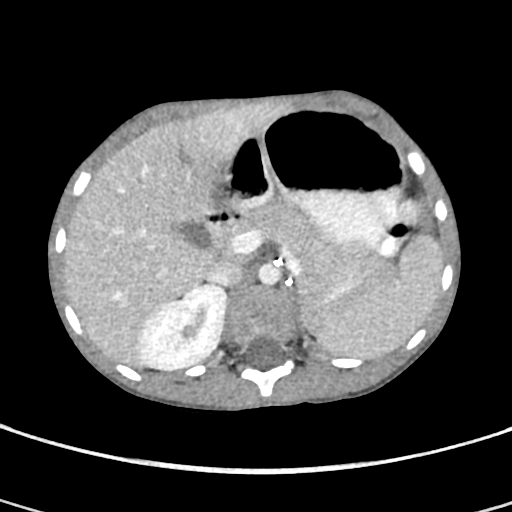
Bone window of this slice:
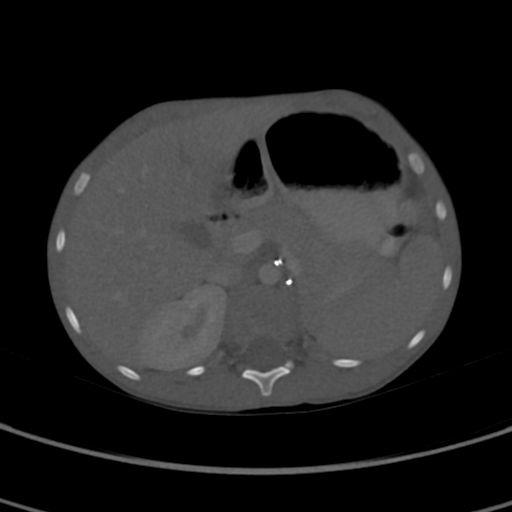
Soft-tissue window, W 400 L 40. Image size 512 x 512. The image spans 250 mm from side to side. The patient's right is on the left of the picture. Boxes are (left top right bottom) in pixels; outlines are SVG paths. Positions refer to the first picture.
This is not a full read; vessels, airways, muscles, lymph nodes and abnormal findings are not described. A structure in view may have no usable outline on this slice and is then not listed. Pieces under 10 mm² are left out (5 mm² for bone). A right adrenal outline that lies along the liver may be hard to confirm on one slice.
Axial CT, male, 5 years old, contrast given.
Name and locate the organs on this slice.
| Label | Position |
|---|---|
| Vertebral canal | (245 335 282 369) |
| Liver | outline M260 101L285 102L290 107L259 131L244 136L233 147L201 220L178 219L169 226L170 231L185 244L211 254L213 263L201 281L146 318L136 342L141 367H131L114 360L100 350L86 333L64 283L66 239L80 199L99 169L144 132L196 114Z |
| Gallbladder | (171 221 213 251) |
| Spleen | outline M422 194L435 218L443 248L440 284L427 317L404 342L379 357L350 358L327 352L317 342L324 323L374 290L397 280L402 251L419 227V198Z |
| Stomach | outline M306 107L342 108L366 117L391 137L403 156L406 179L401 200L381 239L369 253L350 251L324 238L306 216L280 193H274L265 203L252 207H217L213 203L214 191L237 145L248 136L261 132L281 114Z |
| Pancreas | outline M280 203L288 204L299 211L318 235L339 249L341 261L333 271L320 276H308L295 253L268 231L260 228L242 232L238 230L243 218L253 210Z |
| Duodenum | (204 206 243 235) |
| Small bowel | outline M342 250L364 256L375 252L382 257L391 258L397 262V276L394 281L376 287L351 305L328 317L314 336L302 320L298 277L303 274L308 278H318L333 273L343 261Z |
| Large bowel | outline M406 192L417 201L419 206L417 228L403 244L395 257L381 255L376 251V249L392 223Z |
| Right kidney | outline M203 284L220 286L226 294L222 329L213 351L199 363L178 369L163 370L145 363L139 354L138 340L146 321L167 303L180 300L189 289Z |
| Bone | (55 229 65 252); (65 306 81 333); (74 172 90 195); (117 365 140 380); (186 365 205 376); outline M287 361H290L293 365L290 369V372L279 377L273 383L271 393L268 396H264L261 394L260 389L255 382L243 378L241 375L242 372L248 368L260 372H266L278 366H282Z; (332 358 361 367); (407 330 425 349); (408 152 424 174); (435 200 446 220); (441 266 452 289) |
| Body surface (skin) | outline M324 90L351 92L382 106L421 147L449 195L457 222L461 265L455 298L439 334L406 369L378 389L359 397L327 403L236 411L197 409L132 395L115 385L78 350L70 338L54 303L48 277V236L56 207L73 172L113 130L135 114L157 104L198 98L299 95Z |